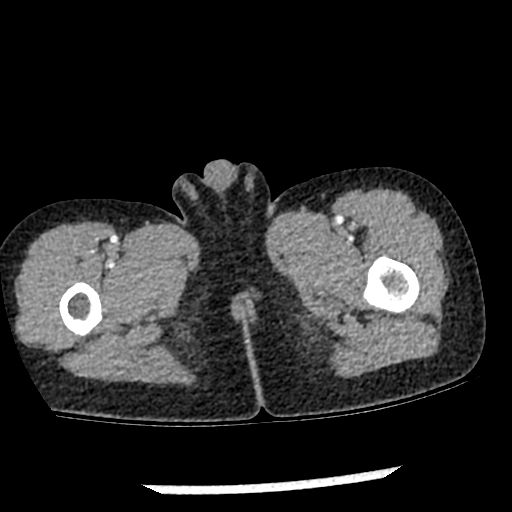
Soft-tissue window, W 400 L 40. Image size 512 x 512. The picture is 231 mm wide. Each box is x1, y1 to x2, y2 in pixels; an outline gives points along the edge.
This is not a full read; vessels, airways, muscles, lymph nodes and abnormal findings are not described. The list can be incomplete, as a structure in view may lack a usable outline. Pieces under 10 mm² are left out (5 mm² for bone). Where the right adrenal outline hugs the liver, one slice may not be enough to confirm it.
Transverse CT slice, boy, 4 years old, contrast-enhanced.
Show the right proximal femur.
Outline [79, 282, 86, 284, 95, 292, 100, 307, 99, 320, 85, 333, 78, 333, 70, 329, 63, 322, 60, 314, 60, 303, 64, 294, 70, 287]; 3.3 cm².
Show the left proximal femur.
Outline [379, 257, 392, 258, 406, 264, 416, 276, 418, 283, 417, 296, 403, 311, 398, 312, 384, 308, 369, 301, 363, 295, 367, 286, 370, 267]; 4.7 cm².
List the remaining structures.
Gonads (testes): x1=178 y1=175 x2=197 y2=200; x1=243 y1=164 x2=257 y2=190; 1.1 cm²
Skin surface: outline [219, 161, 250, 161, 272, 186, 279, 189, 323, 174, 366, 167, 405, 170, 435, 186, 451, 204, 465, 229, 481, 281, 485, 333, 481, 352, 472, 368, 459, 379, 419, 395, 321, 416, 260, 416, 238, 422, 189, 426, 75, 415, 50, 404, 26, 366, 1, 302, 1, 238, 38, 209, 65, 200, 101, 198, 164, 204, 170, 199, 172, 183, 180, 174, 195, 172]